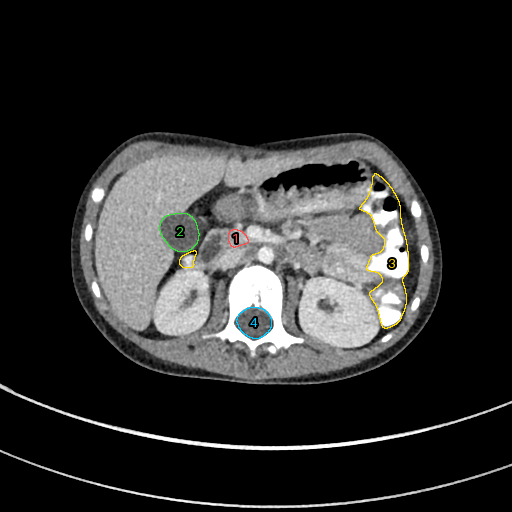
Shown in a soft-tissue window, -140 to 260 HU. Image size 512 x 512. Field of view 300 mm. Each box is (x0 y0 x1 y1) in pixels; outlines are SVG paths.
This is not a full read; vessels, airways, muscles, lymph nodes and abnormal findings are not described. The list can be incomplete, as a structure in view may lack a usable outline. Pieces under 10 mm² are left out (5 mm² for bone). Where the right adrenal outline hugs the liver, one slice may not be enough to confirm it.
Axial CT, 9-year-old female, contrast given.
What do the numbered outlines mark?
1: pancreas
2: gallbladder
3: large bowel
4: vertebral canal
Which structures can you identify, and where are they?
Vertebral canal: (236 307 271 338)
Liver: outline M163 154L236 157L242 162L264 159H296L297 162L246 184L227 185L222 178L185 209L167 212L159 218L157 232L173 257L157 283L149 322L145 329L138 331L117 316L102 289L95 263V239L102 208L116 181L136 164Z
Gallbladder: (159 213 199 251)
Stomach: outline M350 157L364 160L371 172L369 188L360 203L268 223L252 217L249 189L265 177L299 164Z
Pancreas: (228 229 248 247)
Duodenum: (195 227 228 268); (275 240 300 263)
Small bowel: (212 192 250 222); outline M358 212L366 213L370 217L375 233L382 239L381 248L369 254L364 268L379 276L378 283L364 289L324 273L306 272L300 266L304 231L296 220Z
Large bowel: (179 250 196 267); outline M374 173L389 184L399 201L408 251V271L402 279L406 293L405 308L400 320L387 328L382 327L377 308L369 295L382 278L377 272L366 269L370 256L383 248L384 239L376 231L371 216L359 209L369 193Z
Right kidney: outline M186 269H196L207 276L208 314L203 324L191 333L179 335L162 333L157 328L153 318L156 299L165 283L177 272Z
Left kidney: outline M316 277L342 282L358 289L369 298L379 321L377 332L369 341L358 346H336L316 339L302 329L299 321L300 300L307 280Z
Bone: (85 225 91 240); (92 188 103 201); (92 282 100 297); outline M256 265L268 269L278 277L282 290V326L289 335L303 340L287 347L281 346L273 353L268 349L273 345L271 342L257 345L252 354V350L245 342L230 341L226 337L222 339L215 335L224 330L228 324L229 289L234 277L245 267Z with a hole M252 304L264 308L273 320L272 329L254 341L246 337L233 323L235 317Z; (411 201 421 217); (411 297 419 310); (421 245 428 262)
Body surface (skin): outline M147 132L198 134L245 143L353 132L372 136L384 143L421 188L439 235L441 282L435 306L424 326L399 353L382 365L353 377L324 383L268 385L184 377L148 369L126 357L100 332L80 303L72 278L70 244L76 207L92 174L118 146Z